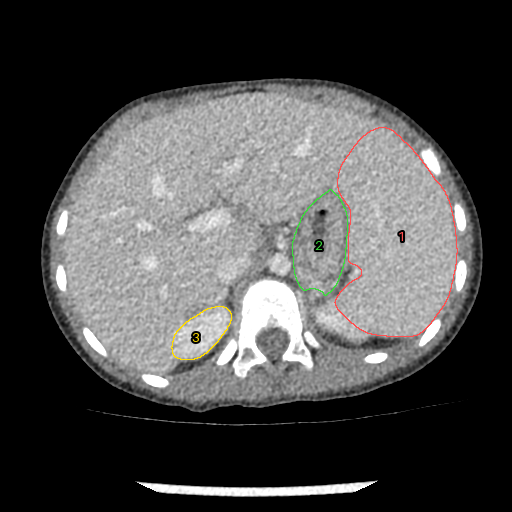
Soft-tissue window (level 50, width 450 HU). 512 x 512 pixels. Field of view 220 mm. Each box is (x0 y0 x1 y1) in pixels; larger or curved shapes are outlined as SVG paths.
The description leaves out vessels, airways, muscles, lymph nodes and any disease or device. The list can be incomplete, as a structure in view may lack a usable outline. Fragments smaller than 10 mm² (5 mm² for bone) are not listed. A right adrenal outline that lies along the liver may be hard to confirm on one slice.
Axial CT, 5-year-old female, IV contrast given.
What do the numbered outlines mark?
1: spleen
2: stomach
3: right kidney
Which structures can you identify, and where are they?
[{"structure": "liver", "location": ["outline M258 92L326 104L369 118L376 124L351 145L330 186L293 217L262 225L263 241L254 257L237 256L224 263L218 277L221 287L215 296L182 321L171 334L169 350L173 361L167 371L149 373L127 367L97 337L72 298L64 257L69 214L92 175L122 135L132 127L220 98Z"]},
{"structure": "right kidney", "location": ["outline M215 306L226 307L231 313L230 323L218 341L200 357L194 359H180L175 357L172 353L171 346L176 331L190 318L207 308Z"]},
{"structure": "right adrenal gland", "location": ["(215 288 228 304)"]},
{"structure": "spinal canal", "location": ["outline M267 328H279L285 331L287 334V345L284 351L277 357H271L266 355L260 350L256 343L255 340L258 334Z"]},
{"structure": "stomach", "location": ["outline M329 189L338 195L345 208L347 235L345 258L338 281L333 289L324 295L317 289L303 290L299 286L294 274L292 241L304 212Z"]},
{"structure": "left adrenal gland", "location": ["(308 290 322 304)"]},
{"structure": "left kidney", "location": ["outline M324 304L333 305L336 310L354 328L367 336L365 340L361 343H355L321 328L316 320L315 310L316 308Z"]},
{"structure": "spleen", "location": ["outline M378 127L393 130L419 156L445 191L455 226L457 253L449 295L431 323L413 336L367 333L351 323L334 302L339 292L361 274V270L348 261L350 210L338 191V172L357 141Z"]},
{"structure": "skeleton", "location": ["(56 210 68 234)", "(56 265 66 291)", "(83 327 106 355)", "(142 374 168 387)", "outline M261 280H275L285 284L293 292L300 312L301 339L312 363L310 368L299 361L282 358L289 345L290 336L286 329L273 323L262 327L254 340L266 360L251 366L243 377L235 373L233 366L239 354L237 348L227 362L222 365L217 363L229 341L238 340L242 300L249 287Z", "(304 331 318 346)", "(364 352 387 363)", "(419 319 440 346)", "(421 149 440 174)", "(454 204 466 231)", "(455 260 466 291)"]},
{"structure": "outer skin contour", "location": ["outline M270 78L330 80L360 88L396 106L436 141L461 176L479 222L481 276L471 309L448 345L426 365L398 381L350 397L266 407L190 411L123 391L86 364L64 336L50 309L42 278L41 245L54 196L89 138L109 117L130 102L173 88Z"]}]